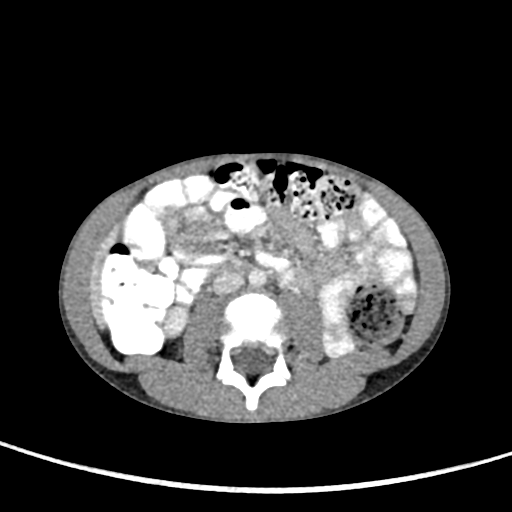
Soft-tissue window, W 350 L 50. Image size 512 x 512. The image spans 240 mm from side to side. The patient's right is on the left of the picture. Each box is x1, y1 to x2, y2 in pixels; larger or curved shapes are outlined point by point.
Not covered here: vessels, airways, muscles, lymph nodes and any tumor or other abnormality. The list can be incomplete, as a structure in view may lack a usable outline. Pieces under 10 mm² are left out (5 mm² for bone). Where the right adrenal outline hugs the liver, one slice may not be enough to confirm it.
CT, axial slice, boy aged 5, contrast given.
Structures:
- Liver: outline [119, 219, 122, 219, 121, 225, 116, 236, 107, 248, 100, 267, 99, 297, 104, 319, 104, 327, 100, 329, 90, 306, 91, 261, 94, 250, 102, 237, 110, 227]
- Large bowel: outline [257, 156, 306, 162, 344, 174, 361, 187, 361, 200, 346, 215, 303, 223, 283, 207, 249, 201, 238, 191, 223, 188, 213, 192, 204, 203, 178, 211, 166, 227, 168, 247, 179, 264, 179, 270, 173, 300, 160, 324, 165, 341, 152, 354, 125, 353, 116, 349, 104, 315, 101, 275, 104, 258, 130, 209, 160, 182, 201, 174, 234, 160]; outline [361, 284, 381, 286, 391, 292, 398, 300, 404, 315, 404, 325, 401, 334, 392, 343, 382, 346, 364, 346, 353, 338, 346, 320, 344, 307, 350, 293]
- Right kidney: outline [171, 305, 185, 306, 189, 311, 189, 318, 187, 324, 181, 333, 175, 338, 165, 336, 162, 329, 162, 322, 166, 312]
- Small bowel: outline [219, 190, 235, 191, 247, 202, 263, 207, 281, 208, 295, 222, 305, 225, 348, 216, 362, 202, 364, 190, 371, 192, 397, 224, 411, 252, 416, 284, 414, 312, 406, 314, 398, 297, 379, 283, 357, 284, 344, 300, 343, 316, 351, 338, 360, 349, 340, 357, 328, 357, 322, 342, 318, 299, 281, 287, 268, 268, 254, 261, 251, 249, 238, 247, 231, 250, 233, 260, 219, 263, 204, 274, 190, 305, 175, 303, 181, 267, 169, 244, 170, 219, 183, 210, 204, 205]
- Bone: outline [250, 293, 263, 294, 275, 303, 280, 315, 271, 330, 279, 335, 281, 342, 278, 348, 258, 339, 243, 340, 240, 344, 231, 347, 229, 358, 233, 370, 252, 388, 263, 376, 274, 370, 273, 367, 281, 354, 290, 375, 284, 385, 266, 388, 259, 395, 257, 406, 253, 410, 247, 408, 246, 397, 239, 388, 223, 383, 217, 376, 225, 347, 222, 337, 233, 329, 226, 318, 226, 309, 236, 298]
- Body surface (skin): outline [243, 154, 325, 160, 362, 172, 403, 197, 435, 235, 449, 274, 450, 294, 445, 322, 426, 357, 383, 393, 349, 409, 307, 420, 268, 423, 207, 421, 169, 413, 126, 395, 99, 376, 70, 341, 60, 314, 59, 277, 68, 246, 87, 215, 116, 190, 171, 164, 202, 156]